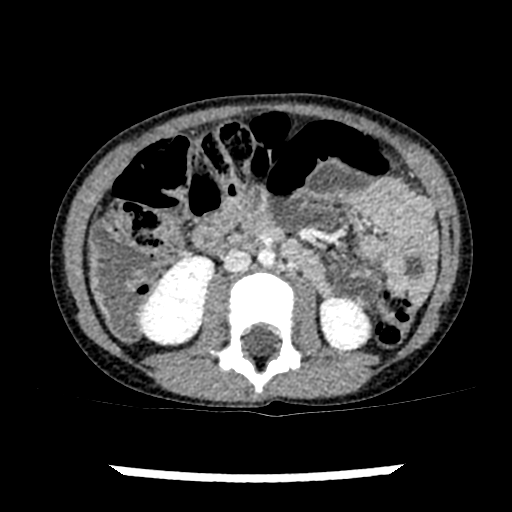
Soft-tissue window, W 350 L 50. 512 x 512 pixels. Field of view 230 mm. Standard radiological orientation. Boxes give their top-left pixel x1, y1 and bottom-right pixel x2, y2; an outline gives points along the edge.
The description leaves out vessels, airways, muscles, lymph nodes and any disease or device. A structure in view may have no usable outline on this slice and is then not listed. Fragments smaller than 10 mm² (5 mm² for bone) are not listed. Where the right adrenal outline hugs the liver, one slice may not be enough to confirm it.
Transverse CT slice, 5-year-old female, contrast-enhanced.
On this slice:
Spinal canal: x1=243 y1=326 x2=276 y2=356
Liver: x1=88 y1=249 x2=94 y2=262
Duodenum: outline [238, 233, 249, 236, 258, 244, 259, 247, 256, 255, 254, 256, 248, 251, 237, 248, 227, 250, 225, 252, 221, 251, 220, 247, 222, 242, 233, 234]
Small intestine: outline [315, 119, 338, 120, 373, 136, 397, 170, 432, 201, 439, 232, 438, 265, 433, 289, 419, 307, 411, 297, 388, 284, 381, 267, 356, 254, 355, 247, 362, 237, 372, 233, 382, 239, 388, 232, 355, 207, 347, 208, 328, 232, 305, 226, 290, 235, 303, 247, 318, 253, 334, 294, 326, 298, 302, 277, 294, 261, 281, 256, 279, 248, 287, 237, 280, 228, 246, 231, 240, 226, 234, 227, 218, 245, 221, 261, 193, 247, 191, 234, 196, 223, 190, 216, 188, 199, 192, 176, 196, 173, 207, 176, 216, 184, 223, 198, 243, 196, 252, 181, 255, 150, 262, 147, 267, 152, 272, 151, 305, 123]
Large intestine: outline [276, 110, 288, 115, 289, 132, 270, 150, 259, 144, 254, 148, 250, 160, 250, 181, 243, 193, 223, 196, 210, 176, 202, 172, 191, 174, 187, 213, 183, 218, 186, 247, 141, 304, 138, 314, 141, 337, 130, 344, 119, 341, 110, 331, 91, 290, 89, 267, 96, 253, 88, 244, 90, 227, 112, 201, 110, 187, 115, 177, 137, 151, 152, 142, 176, 133, 183, 133, 194, 140, 223, 122, 247, 122, 262, 112]; x1=373 y1=287 x2=415 y2=349
Right kidney: outline [193, 256, 204, 256, 214, 265, 214, 271, 207, 284, 201, 324, 196, 333, 183, 343, 156, 343, 144, 334, 141, 323, 142, 308, 166, 273, 180, 261]
Left kidney: x1=320 y1=296 x2=370 y2=350
Bones: outline [255, 273, 271, 274, 291, 288, 293, 303, 289, 336, 292, 347, 299, 354, 298, 367, 274, 374, 259, 392, 243, 374, 232, 368, 223, 369, 218, 355, 231, 343, 231, 290, 239, 280] with a hole [258, 321, 276, 326, 283, 340, 279, 356, 268, 364, 262, 374, 257, 374, 253, 366, 242, 357, 239, 340, 243, 330]
Skin surface: outline [283, 93, 330, 96, 382, 112, 420, 133, 446, 159, 463, 194, 472, 237, 469, 284, 453, 323, 432, 353, 404, 381, 385, 393, 354, 403, 327, 406, 279, 404, 240, 410, 167, 401, 123, 385, 85, 354, 66, 325, 54, 294, 50, 248, 56, 216, 68, 188, 105, 143, 151, 116, 209, 98]